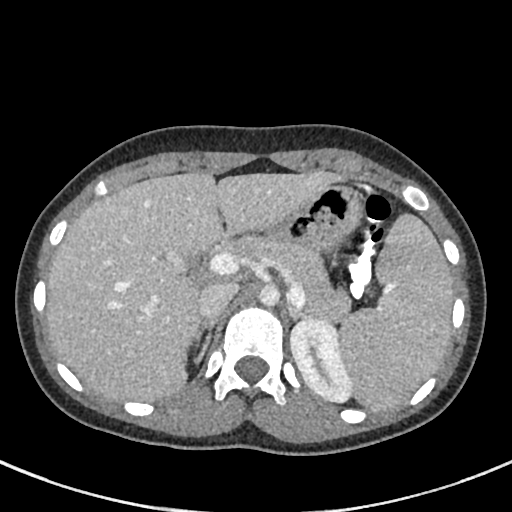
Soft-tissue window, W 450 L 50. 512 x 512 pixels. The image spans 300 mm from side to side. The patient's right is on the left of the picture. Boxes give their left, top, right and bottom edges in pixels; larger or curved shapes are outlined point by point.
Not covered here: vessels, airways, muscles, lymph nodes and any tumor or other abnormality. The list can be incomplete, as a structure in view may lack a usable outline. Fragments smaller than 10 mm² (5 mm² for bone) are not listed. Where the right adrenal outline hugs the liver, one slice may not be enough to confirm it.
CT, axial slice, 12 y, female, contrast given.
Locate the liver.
Outline (307, 172) (335, 173) (344, 180) (326, 184) (297, 210) (269, 226) (234, 233) (216, 241) (191, 264) (189, 281) (195, 289) (200, 319) (184, 362) (186, 380) (165, 400) (149, 403) (97, 394) (84, 387) (72, 368) (56, 354) (46, 320) (48, 269) (58, 243) (90, 205) (143, 180) (173, 174) (204, 174) (216, 184) (224, 178) (247, 174) (293, 175) with a hole (165, 249) (176, 251) (189, 269) (183, 274) (171, 269) (161, 258).
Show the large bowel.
Outline (370, 192) (378, 192) (389, 198) (394, 206) (394, 214) (373, 261) (372, 273) (377, 292) (373, 296) (356, 299) (342, 281) (337, 264) (340, 254) (360, 226) (363, 201).
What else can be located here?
Vertebral canal: left=235, top=356, right=268, bottom=383
Gallbladder: left=162, top=250, right=188, bottom=273
Spleen: outline (405, 213) (416, 216) (425, 224) (449, 266) (454, 294) (451, 337) (437, 370) (408, 399) (390, 409) (373, 410) (355, 398) (354, 382) (341, 352) (339, 328) (355, 309) (376, 307) (385, 288) (375, 275) (375, 263) (391, 226)
Stomach: outline (331, 185) (346, 185) (356, 193) (359, 198) (359, 218) (350, 234) (329, 252) (323, 254) (305, 245) (267, 237) (262, 233) (293, 215) (318, 192)
Pancreas: outline (237, 236) (257, 236) (317, 252) (325, 265) (332, 288) (334, 290) (339, 286) (349, 295) (351, 306) (348, 312) (338, 321) (308, 313) (305, 310) (304, 289) (296, 274) (283, 263) (267, 256) (255, 260) (237, 253) (218, 252) (209, 261) (210, 270) (218, 275) (233, 274) (235, 280) (198, 288) (191, 276) (196, 260) (223, 240)
Right adrenal: outline (205, 317) (211, 318) (213, 320) (213, 326) (207, 348) (197, 365) (191, 358) (191, 352) (195, 335) (201, 322)
Left adrenal: left=285, top=303, right=309, bottom=321
Left kidney: outline (311, 318) (327, 321) (337, 332) (341, 361) (352, 382) (351, 396) (343, 402) (329, 401) (313, 391) (304, 381) (294, 359) (290, 346) (291, 331) (300, 321)
Bone: left=33, top=281, right=45, bottom=310; left=50, top=221, right=66, bottom=244; outline (58, 364) (64, 365) (76, 377) (82, 388) (80, 390) (73, 388) (60, 375) (57, 368); left=96, top=181, right=106, bottom=194; left=125, top=402, right=153, bottom=415; outline (249, 308) (269, 312) (281, 326) (282, 359) (279, 379) (285, 388) (282, 394) (285, 401) (282, 404) (278, 403) (272, 394) (256, 385) (270, 368) (259, 355) (247, 354) (236, 361) (233, 369) (248, 386) (232, 388) (222, 399) (216, 398) (214, 386) (222, 367) (220, 366) (210, 376) (206, 376) (208, 362) (215, 351) (220, 352) (223, 359) (226, 357) (223, 345) (231, 318); left=284, top=363, right=299, bottom=387; left=340, top=409, right=365, bottom=423; left=403, top=186, right=428, bottom=209; left=410, top=378, right=435, bottom=404; left=444, top=240, right=459, bottom=263; left=452, top=299, right=464, bottom=327
Body surface (skin): outline (200, 124) (332, 124) (355, 128) (399, 150) (444, 191) (465, 220) (477, 245) (485, 279) (486, 313) (481, 343) (471, 371) (457, 395) (438, 415) (388, 441) (330, 455) (281, 455) (252, 449) (184, 450) (141, 443) (88, 427) (67, 415) (45, 394) (24, 356) (14, 304) (18, 267) (34, 223) (69, 181) (117, 144) (159, 128)